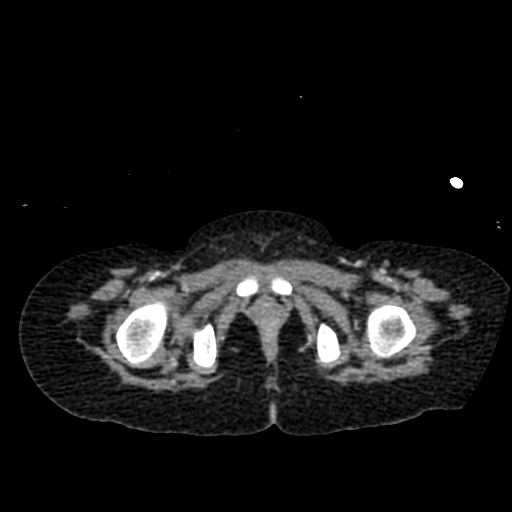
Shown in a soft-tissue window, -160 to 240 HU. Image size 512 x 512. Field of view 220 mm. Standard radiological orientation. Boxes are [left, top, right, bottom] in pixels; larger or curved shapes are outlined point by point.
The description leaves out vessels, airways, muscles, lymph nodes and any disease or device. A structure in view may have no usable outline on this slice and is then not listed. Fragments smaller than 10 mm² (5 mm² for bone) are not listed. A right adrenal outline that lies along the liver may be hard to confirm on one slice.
Transverse CT slice, girl under 2 years old, with intravenous and oral contrast.
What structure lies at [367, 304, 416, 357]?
Upper left femur.
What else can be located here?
Upper right femur: [116, 301, 167, 363]
Rectum: [258, 316, 281, 360]
Remaining bones: [194, 325, 216, 366]; [237, 279, 257, 295]; [272, 279, 291, 294]; [317, 324, 339, 362]
Body surface (skin): outline 253,210 277,210 308,217 349,245 395,240 441,246 468,253 492,267 509,285 510,301 488,361 469,395 455,407 382,426 320,435 265,431 240,436 196,436 149,432 85,419 64,410 43,393 22,356 19,322 30,292 49,270 72,256 111,246 144,244 172,248 218,218